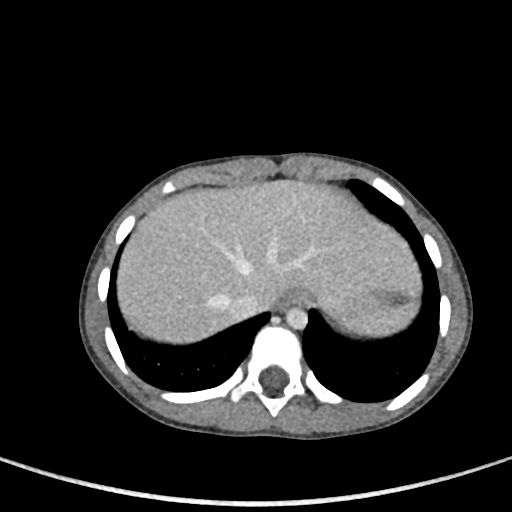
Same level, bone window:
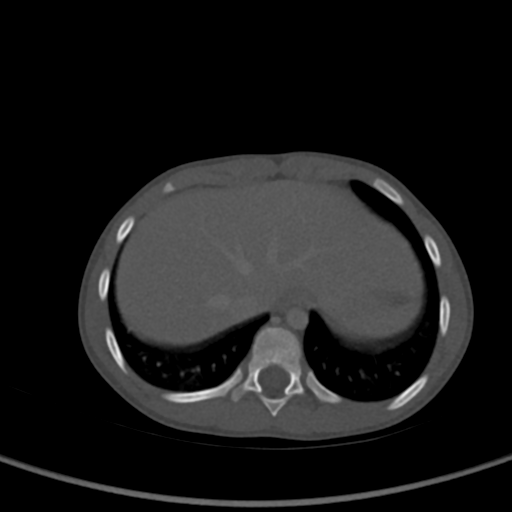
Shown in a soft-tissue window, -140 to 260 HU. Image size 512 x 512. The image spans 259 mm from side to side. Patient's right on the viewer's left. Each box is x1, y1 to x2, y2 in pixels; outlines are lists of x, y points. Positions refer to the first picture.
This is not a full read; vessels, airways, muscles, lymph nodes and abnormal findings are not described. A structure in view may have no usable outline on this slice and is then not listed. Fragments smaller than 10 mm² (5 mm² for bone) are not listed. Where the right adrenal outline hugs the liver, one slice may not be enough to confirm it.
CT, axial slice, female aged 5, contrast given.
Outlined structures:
| Structure | Location |
|---|---|
| Right lung | outline [112, 287, 117, 310, 127, 331, 142, 342, 167, 349, 195, 346, 264, 314, 268, 319, 255, 332, 245, 356, 220, 383, 193, 391, 164, 389, 143, 379, 125, 359, 108, 309]; 15.5 cm² |
| Liver | outline [284, 179, 331, 187, 395, 231, 410, 250, 417, 266, 421, 285, 419, 298, 413, 299, 394, 289, 376, 288, 366, 292, 341, 317, 335, 318, 325, 312, 307, 288, 290, 285, 277, 294, 270, 307, 200, 340, 184, 344, 146, 338, 128, 323, 118, 301, 117, 273, 130, 235, 150, 210, 166, 198, 187, 190]; 87.5 cm² |
| Spinal canal | outline [268, 367, 282, 368, 287, 375, 287, 382, 285, 386, 276, 393, 266, 391, 262, 387, 259, 380, 262, 370] |
| Esophagus | outline [293, 287, 302, 288, 308, 292, 308, 303, 300, 307, 281, 306, 278, 303, 278, 298, 280, 294, 284, 290]; 1.4 cm² |
| Left lung | outline [354, 180, 370, 186, 405, 213, 433, 265, 439, 293, 437, 335, 429, 360, 418, 377, 402, 391, 378, 401, 356, 401, 329, 389, 319, 381, 304, 354, 304, 332, 312, 311, 346, 345, 375, 351, 391, 347, 401, 340, 423, 312, 426, 284, 412, 245, 392, 223, 375, 213, 352, 190, 350, 183]; 24.2 cm² |
| Spleen | outline [412, 301, 417, 301, 419, 303, 415, 315, 404, 327, 393, 333, 386, 335, 359, 335, 350, 333, 342, 327, 342, 322, 347, 317, 394, 309, 404, 306]; 4.1 cm² |
| Stomach | outline [380, 290, 404, 294, 408, 298, 408, 300, 406, 303, 402, 305, 380, 309, 372, 312, 352, 312, 352, 309, 365, 296, 372, 292]; 2.2 cm² |
| Bones | x1=98 y1=269 x2=109 y2=299; x1=106 y1=329 x2=125 y2=371; x1=116 y1=217 x2=133 y2=241; outline [266, 328, 282, 328, 289, 331, 299, 346, 300, 382, 303, 390, 301, 393, 292, 395, 275, 414, 270, 412, 260, 396, 253, 391, 244, 392, 236, 400, 230, 392, 190, 403, 177, 403, 164, 397, 166, 394, 215, 388, 238, 370, 241, 371, 243, 381, 248, 375, 248, 365, 256, 338] with a hole [273, 363, 281, 366, 290, 377, 284, 395, 276, 399, 265, 397, 261, 393, 258, 381, 260, 371]; x1=165 y1=184 x2=172 y2=190; outline [309, 373, 311, 373, 323, 387, 335, 394, 339, 398, 339, 400, 335, 403, 332, 403, 323, 401, 318, 398, 306, 383, 306, 377]; x1=374 y1=179 x2=402 y2=203; outline [423, 376, 426, 376, 427, 380, 424, 386, 416, 395, 396, 409, 391, 409, 389, 407, 390, 404, 400, 394]; x1=424 y1=236 x2=441 y2=266; x1=440 y1=297 x2=449 y2=333 |
| Skin surface | outline [291, 152, 337, 155, 374, 166, 399, 182, 440, 225, 461, 261, 472, 300, 471, 331, 457, 366, 442, 387, 407, 417, 375, 431, 346, 437, 301, 441, 217, 435, 179, 429, 146, 415, 101, 375, 90, 359, 80, 333, 82, 281, 100, 236, 138, 191, 168, 170, 212, 158] |